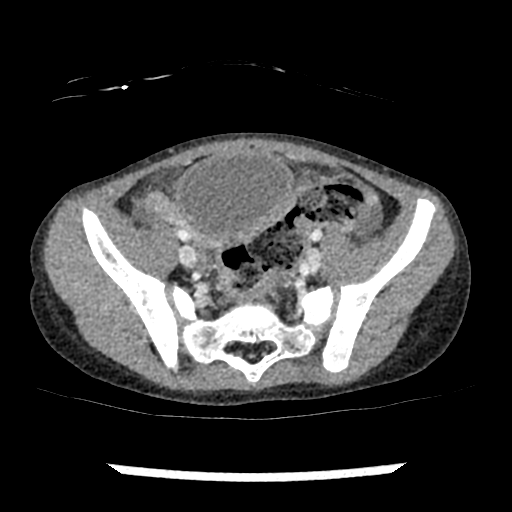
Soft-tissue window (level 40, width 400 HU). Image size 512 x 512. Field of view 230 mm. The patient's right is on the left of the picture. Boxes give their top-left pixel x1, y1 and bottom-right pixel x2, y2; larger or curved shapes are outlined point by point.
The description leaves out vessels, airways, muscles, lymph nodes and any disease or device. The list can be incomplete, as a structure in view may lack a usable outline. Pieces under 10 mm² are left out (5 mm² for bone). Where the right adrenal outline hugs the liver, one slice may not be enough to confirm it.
Axial CT image, 5-year-old female, contrast-enhanced.
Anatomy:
Large intestine: x1=134 y1=190 x2=177 y2=224; outline [311, 177, 360, 187, 369, 198, 367, 211, 354, 223, 315, 225, 309, 232, 309, 250, 297, 262, 297, 272, 282, 279, 268, 292, 243, 301, 228, 296, 216, 266, 219, 250, 259, 229, 289, 201, 296, 190, 296, 182] with a hole [243, 261, 255, 262, 263, 275, 260, 282, 247, 291, 240, 290, 233, 281, 233, 273]; 18.4 cm²
Urinary bladder: outline [245, 149, 260, 150, 279, 160, 291, 174, 293, 191, 272, 215, 248, 234, 232, 240, 212, 238, 196, 228, 178, 207, 174, 197, 176, 185, 196, 163, 211, 156]; 16.0 cm²
Rectum: x1=235 y1=263 x2=260 y2=289; 1.1 cm²
Bones: outline [85, 208, 96, 215, 116, 249, 135, 269, 164, 285, 166, 301, 173, 312, 178, 337, 176, 363, 173, 367, 165, 363, 129, 297, 95, 258, 83, 225]; outline [176, 286, 193, 302, 197, 320, 214, 322, 236, 308, 261, 306, 286, 327, 303, 325, 313, 335, 314, 342, 306, 353, 273, 362, 256, 381, 250, 381, 241, 370, 222, 359, 198, 361, 189, 351, 183, 337, 184, 328, 195, 320, 182, 316, 178, 311, 172, 294] with a hole [256, 335, 261, 339, 273, 340, 278, 346, 257, 364, 250, 365, 221, 350, 229, 340, 253, 342]; x1=300 y1=286 x2=332 y2=325; outline [418, 199, 428, 200, 435, 209, 419, 251, 374, 296, 357, 331, 347, 365, 335, 372, 326, 369, 323, 365, 323, 352, 336, 319, 340, 288, 369, 280, 391, 259, 409, 231]
Skin surface: outline [240, 132, 288, 134, 331, 144, 425, 182, 446, 198, 465, 236, 470, 281, 459, 327, 435, 360, 403, 379, 342, 395, 205, 407, 158, 399, 101, 381, 73, 365, 49, 344, 36, 322, 31, 305, 31, 248, 40, 224, 59, 199, 77, 186, 170, 146, 195, 138]